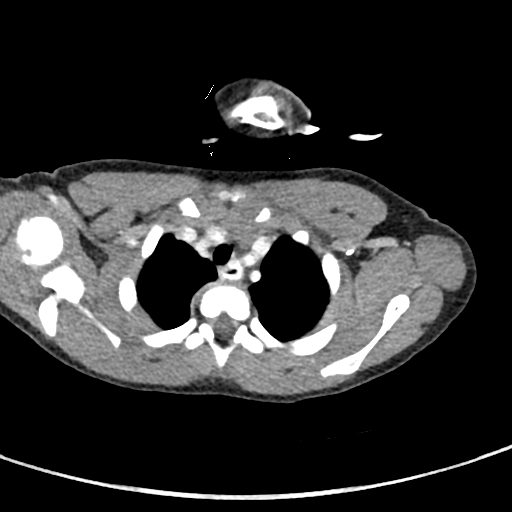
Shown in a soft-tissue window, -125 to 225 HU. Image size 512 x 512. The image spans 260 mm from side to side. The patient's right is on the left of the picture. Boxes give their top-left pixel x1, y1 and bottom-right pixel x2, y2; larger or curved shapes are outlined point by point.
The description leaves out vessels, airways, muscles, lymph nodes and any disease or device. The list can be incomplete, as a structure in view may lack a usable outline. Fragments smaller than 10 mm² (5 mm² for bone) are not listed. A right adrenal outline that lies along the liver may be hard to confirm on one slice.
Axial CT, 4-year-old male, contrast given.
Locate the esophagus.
At x1=220 y1=258 x2=243 y2=281; 1.0 cm².
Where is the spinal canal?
At x1=213 y1=313 x2=235 y2=340.
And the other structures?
Right lung: outline [165, 236, 172, 236, 175, 240, 186, 244, 215, 269, 214, 278, 201, 284, 191, 294, 187, 318, 174, 327, 159, 324, 143, 305, 138, 293, 138, 284, 144, 267]; 11.3 cm²
Left lung: outline [284, 237, 310, 252, 327, 287, 327, 297, 318, 317, 301, 333, 289, 339, 279, 339, 263, 325, 251, 291, 252, 286, 262, 279, 264, 259]; 13.9 cm²
Bones: x1=16 y1=217 x2=62 y2=265; outline [63, 265, 66, 265, 75, 273, 82, 282, 84, 289, 77, 303, 61, 297, 56, 300, 56, 329, 53, 335, 49, 335, 40, 320, 38, 314, 39, 307, 44, 300, 50, 296, 55, 296, 57, 293, 53, 288, 43, 285, 41, 280, 46, 274]; outline [102, 327, 108, 330, 119, 339, 120, 341, 116, 347]; x1=119 y1=278 x2=136 y2=310; x1=142 y1=225 x2=162 y2=257; outline [191, 319, 195, 320, 195, 325, 188, 334, 189, 336, 198, 333, 199, 327, 203, 323, 205, 323, 210, 326, 213, 332, 212, 342, 215, 345, 223, 350, 232, 346, 233, 347, 228, 353, 226, 360, 222, 365, 218, 364, 214, 351, 210, 343, 205, 338, 199, 345, 191, 349, 186, 346, 185, 338, 179, 342, 167, 343, 159, 347, 151, 346, 144, 340, 144, 337, 146, 336, 177, 328]; x1=180 y1=198 x2=199 y2=217; x1=200 y1=286 x2=249 y2=319; x1=232 y1=96 x2=283 y2=129; outline [254, 318, 257, 319, 263, 328, 280, 343, 281, 346, 269, 347, 261, 340, 260, 342, 262, 344, 262, 350, 257, 353, 250, 351, 244, 347, 240, 342, 234, 342, 233, 338, 235, 333, 241, 325, 244, 325, 246, 327, 247, 332, 251, 336, 258, 340, 259, 339, 250, 326]; x1=256 y1=208 x2=269 y2=221; outline [332, 324, 335, 325, 335, 329, 331, 337, 326, 344, 317, 351, 305, 355, 299, 355, 292, 351, 294, 348, 292, 344, 294, 342, 310, 336]; x1=293 y1=230 x2=308 y2=243; outline [400, 294, 407, 296, 409, 305, 365, 355, 357, 369, 347, 374, 336, 373, 326, 376, 322, 375, 322, 369, 336, 361, 358, 352, 375, 337, 382, 326, 383, 317, 389, 302]; x1=322 y1=254 x2=339 y2=293
Skin surface: outline [99, 159, 136, 159, 235, 171, 335, 167, 361, 173, 420, 207, 465, 240, 475, 263, 473, 290, 457, 317, 420, 352, 384, 375, 333, 395, 290, 403, 269, 403, 217, 395, 140, 391, 95, 379, 62, 363, 1, 319, 0, 180, 1, 175, 49, 170]; outline [246, 76, 271, 80, 303, 101, 311, 111, 309, 122, 299, 130, 300, 133, 286, 133, 271, 139, 256, 139, 247, 138, 228, 129, 216, 108, 215, 94, 224, 85]